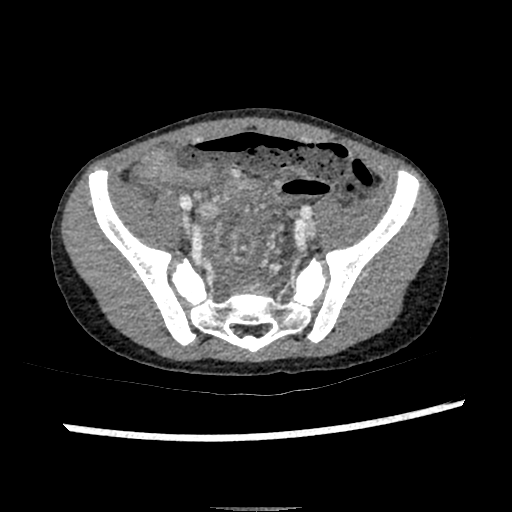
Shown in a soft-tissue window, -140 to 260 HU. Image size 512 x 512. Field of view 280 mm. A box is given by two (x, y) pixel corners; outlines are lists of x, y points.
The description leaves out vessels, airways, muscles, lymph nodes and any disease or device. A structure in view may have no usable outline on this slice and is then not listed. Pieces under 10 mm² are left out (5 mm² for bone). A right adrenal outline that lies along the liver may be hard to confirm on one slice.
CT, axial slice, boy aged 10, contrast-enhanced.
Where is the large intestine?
At (129, 147)-(175, 183); (271, 178)-(335, 204); (338, 157)-(375, 200).
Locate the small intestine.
Outline (245, 130) (301, 142) (337, 141) (352, 155) (347, 174) (337, 183) (306, 175) (290, 177) (276, 184) (268, 196) (274, 207) (274, 217) (264, 228) (253, 255) (242, 265) (221, 267) (209, 260) (202, 242) (202, 230) (222, 214) (223, 208) (217, 204) (221, 196) (210, 193) (205, 187) (188, 189) (168, 185) (166, 180) (176, 170) (177, 162) (164, 145) (198, 143) with a hole (230, 167) (236, 167) (244, 174) (235, 178) (229, 171).
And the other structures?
- Skeleton: outline (96, 170) (107, 172) (110, 202) (127, 230) (144, 245) (167, 252) (171, 256) (166, 270) (167, 283) (185, 314) (190, 331) (195, 335) (186, 345) (173, 337) (157, 304) (135, 269) (99, 226) (89, 189) (89, 175); outline (185, 258) (201, 278) (206, 298) (215, 304) (222, 304) (235, 295) (254, 294) (271, 298) (284, 306) (294, 300) (296, 279) (314, 258) (320, 263) (325, 283) (321, 293) (308, 306) (309, 321) (302, 329) (287, 333) (253, 352) (204, 332) (192, 322) (190, 312) (194, 306) (179, 293) (172, 281) (176, 266) with a hole (233, 322) (270, 322) (273, 327) (260, 338) (239, 338) (228, 326); outline (401, 170) (415, 177) (419, 184) (409, 215) (398, 231) (363, 266) (332, 328) (322, 339) (313, 342) (308, 335) (313, 329) (331, 278) (326, 254) (357, 244) (375, 228) (392, 202) (398, 172)
- Outer skin contour: outline (239, 108) (276, 108) (320, 118) (400, 153) (432, 183) (447, 218) (447, 278) (432, 320) (409, 345) (383, 359) (342, 370) (253, 376) (198, 375) (163, 370) (123, 357) (99, 343) (75, 319) (56, 281) (50, 247) (54, 216) (73, 177) (94, 157) (143, 134) (206, 112)